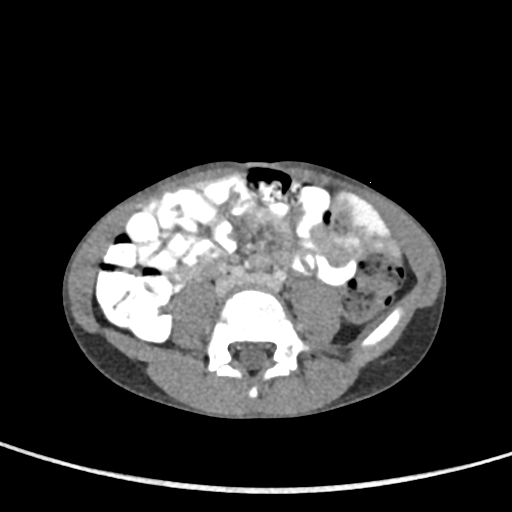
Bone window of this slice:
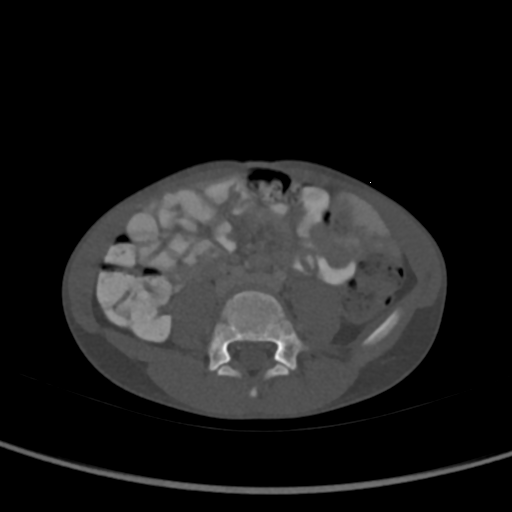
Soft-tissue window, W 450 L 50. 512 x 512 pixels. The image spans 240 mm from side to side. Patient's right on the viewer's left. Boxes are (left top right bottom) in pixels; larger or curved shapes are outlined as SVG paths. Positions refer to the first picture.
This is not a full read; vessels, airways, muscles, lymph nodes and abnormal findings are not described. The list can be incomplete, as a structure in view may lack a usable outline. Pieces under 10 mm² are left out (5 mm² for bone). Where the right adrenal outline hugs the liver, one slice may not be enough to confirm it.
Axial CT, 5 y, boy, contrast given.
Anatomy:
Large bowel: outline M120 230H125L135 244L137 260L134 267L137 277L155 305L172 317L170 335L163 342H149L127 328L114 326L98 305V262L112 236Z; outline M251 165L280 168L306 181L312 182L313 185H306L300 189V201L296 207H292L283 201L262 203L257 194L250 191L245 184L244 171L247 166Z; (332 208 351 235); outline M374 251L383 253L390 262L401 265L406 271V279L403 285L395 291L394 302L390 308L356 325L342 312L340 306L341 291L345 283L356 273L357 261Z
Small bowel: outline M237 171H242L245 189L254 193L262 205L281 202L295 209L302 202V188L310 186H321L332 193L343 189L355 192L381 216L403 262L390 260L381 250L367 251L355 261V273L337 288L276 268L250 270L234 264L212 279L188 283L165 306H158L136 270L138 249L125 227L126 223L145 203L166 190Z
Bone: outline M245 290L261 291L273 296L297 337L306 347L297 353L296 367L287 375L264 377L266 371L277 363L273 358L277 346L272 341L243 340L228 344L230 360L227 364L240 373L239 377L218 375L208 368V348L216 325L226 321L222 318L226 302Z; outline M397 309L400 311L399 318L396 324L389 332L375 343L364 345V340L390 314Z
Body surface (skin): outline M217 161L262 166L308 162L324 166L383 194L426 230L443 261L445 296L435 336L422 359L407 375L379 393L329 411L298 417L235 419L193 413L142 397L113 382L88 359L70 329L63 304L64 275L77 245L102 216L129 196L181 170Z